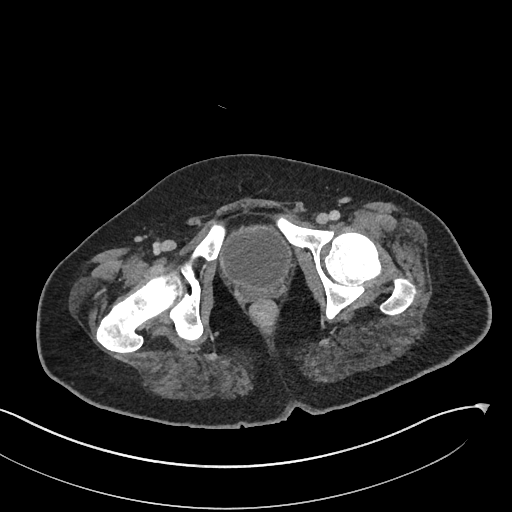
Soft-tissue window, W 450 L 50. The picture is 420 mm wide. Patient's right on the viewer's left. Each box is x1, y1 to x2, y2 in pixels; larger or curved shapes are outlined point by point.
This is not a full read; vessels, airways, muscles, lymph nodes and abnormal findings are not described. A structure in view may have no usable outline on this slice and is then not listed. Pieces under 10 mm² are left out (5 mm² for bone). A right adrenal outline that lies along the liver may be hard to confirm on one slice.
Axial CT, 15 y, male, with contrast.
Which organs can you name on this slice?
Upper right femur, bladder, rectum and head of the left femur.
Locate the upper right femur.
Outline [172, 271, 177, 274, 182, 284, 181, 298, 167, 309, 141, 322, 134, 329, 134, 333, 143, 339, 140, 347, 134, 351, 122, 352, 103, 346, 97, 340, 96, 332, 100, 321, 114, 304, 134, 293, 151, 278].
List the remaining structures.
- Bladder: outline [251, 224, 264, 224, 275, 228, 291, 248, 292, 260, 289, 271, 284, 281, 275, 288, 258, 289, 236, 283, 224, 273, 220, 265, 220, 249, 228, 235, 240, 226]
- Rectum: outline [261, 298, 267, 298, 272, 300, 278, 307, 278, 313, 276, 318, 273, 322, 269, 324, 259, 322, 251, 315, 249, 311, 250, 305, 254, 301]
- Head of the left femur: outline [349, 232, 361, 234, 374, 244, 381, 267, 377, 275, 358, 285, 346, 285, 335, 280, 325, 264, 325, 259, 332, 246, 332, 241, 339, 235]; outline [397, 278, 402, 278, 412, 283, 415, 287, 415, 294, 411, 303, 403, 311, 397, 314, 386, 314, 379, 307, 392, 295, 395, 288, 394, 280]
- Remaining bones: outline [186, 265, 191, 267, 193, 276, 200, 287, 199, 318, 202, 323, 203, 331, 201, 335, 194, 340, 188, 340, 181, 337, 176, 330, 173, 320, 170, 317, 171, 310, 181, 301, 186, 294, 190, 295, 192, 292, 191, 285, 182, 273, 182, 269]; outline [214, 225, 221, 226, 224, 230, 223, 239, 217, 256, 215, 259, 212, 260, 207, 260, 201, 255, 193, 257, 195, 249]; outline [280, 218, 300, 227, 332, 231, 333, 235, 331, 239, 325, 243, 319, 251, 319, 262, 323, 273, 335, 284, 339, 283, 346, 286, 360, 285, 363, 287, 364, 290, 332, 318, 330, 319, 326, 315, 326, 291, 317, 272, 312, 251, 308, 247, 296, 246, 288, 240, 278, 226, 278, 220]
- Body surface (skin): outline [234, 154, 276, 156, 340, 170, 384, 184, 430, 210, 449, 229, 487, 293, 491, 320, 485, 335, 450, 363, 374, 397, 326, 413, 298, 409, 277, 423, 233, 429, 168, 425, 130, 417, 92, 405, 52, 379, 38, 354, 36, 318, 40, 296, 53, 270, 95, 230, 168, 175, 196, 162]